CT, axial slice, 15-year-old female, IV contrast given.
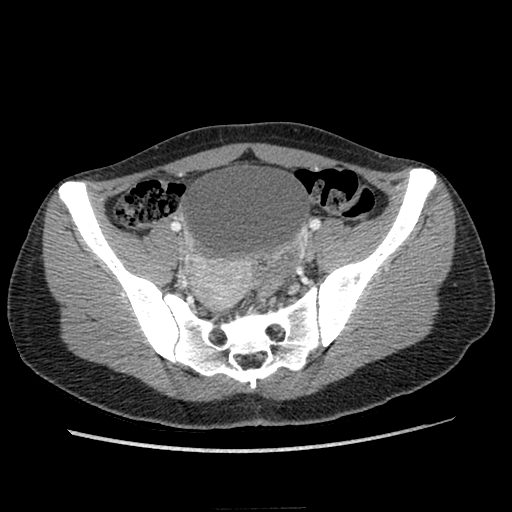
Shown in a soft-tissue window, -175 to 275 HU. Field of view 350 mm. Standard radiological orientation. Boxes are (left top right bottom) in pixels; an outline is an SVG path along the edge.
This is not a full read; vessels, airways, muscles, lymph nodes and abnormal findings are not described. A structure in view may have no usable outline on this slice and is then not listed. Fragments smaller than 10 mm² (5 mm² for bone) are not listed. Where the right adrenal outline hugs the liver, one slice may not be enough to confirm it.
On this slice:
Large bowel: outline M147 178L183 182L186 185V190L180 206L173 215L157 223L137 229L128 227L115 216L114 205L119 197L133 184Z; outline M265 255L270 256L271 274L275 277L280 278L282 280V283L262 304H259L255 298L256 291L253 286V278L255 271L253 260L257 257Z; outline M325 167H346L355 170L360 181L371 188L375 194L377 201L375 208L363 217L350 219L315 204L305 186L293 171L296 168L318 169Z
Bladder: outline M244 165L283 170L299 181L308 198V214L303 226L285 245L257 256L218 258L196 252L183 211L190 186L213 172Z
Uterus with cervix: outline M194 256L220 261L249 260L253 267L252 278L243 296L232 305L221 310H213L203 305L194 295L190 284L189 269Z
Gonad: outline M293 249H298L300 252L296 270L291 275L288 276H279L274 274L272 272L273 261L278 256Z
Bone: outline M418 168L431 171L436 181L426 196L414 228L378 267L342 330L326 346L319 337L318 344L307 353L299 369L280 366L264 378H257L253 388L249 381L241 382L224 373L202 374L189 365L169 360L152 347L130 308L126 291L83 240L58 192L66 182L84 183L101 232L122 265L130 273L154 284L162 298L167 294L176 295L197 318L210 322L212 328L207 338L220 348L228 339L222 324H228L236 317L264 315L290 306L313 287L319 291L320 285L335 269L361 261L373 253L395 221L410 171Z with a hole M271 323H278L284 328L286 336L282 342L270 340L265 334V328Z with a hole M261 349L268 356L258 369L244 371L232 357L235 353L251 354Z
Body surface (skin): outline M258 122H294L313 126L377 152L421 162L442 174L465 205L488 263L495 305L487 330L442 378L428 387L372 409L311 427L183 431L109 415L75 400L37 375L24 361L16 344L8 317L7 298L18 253L48 193L69 176L119 162L178 134L207 126Z